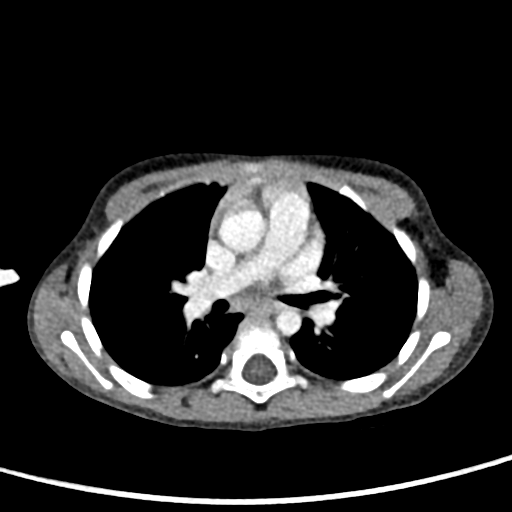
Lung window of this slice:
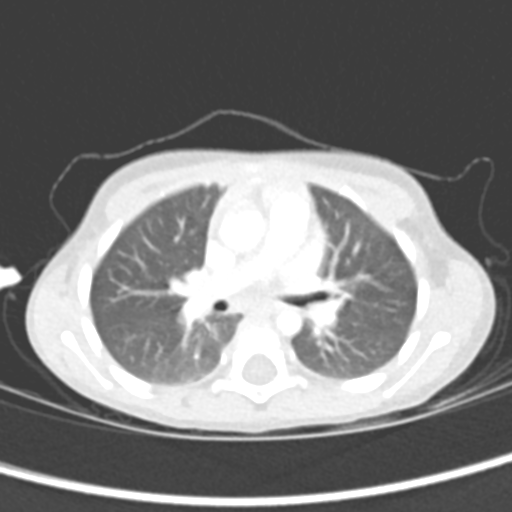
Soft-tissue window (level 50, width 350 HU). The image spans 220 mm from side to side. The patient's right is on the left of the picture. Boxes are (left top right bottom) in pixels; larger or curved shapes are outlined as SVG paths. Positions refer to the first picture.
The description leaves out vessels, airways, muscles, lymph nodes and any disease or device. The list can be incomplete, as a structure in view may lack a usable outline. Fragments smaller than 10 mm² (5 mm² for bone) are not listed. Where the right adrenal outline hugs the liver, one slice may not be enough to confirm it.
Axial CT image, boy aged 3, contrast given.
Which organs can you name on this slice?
Right lung, heart, thymus, esophagus, spinal canal and left lung.
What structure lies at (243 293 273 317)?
Esophagus.
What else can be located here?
Right lung: outline M212 185L220 190V195L207 225L203 263L180 277H171L166 292L185 299L177 318L183 327L180 345L184 350L196 324L203 326L214 340L218 338L216 325L208 319L213 314L239 315L240 318L231 338L219 349L217 362L208 371L170 382L143 379L112 356L94 324L90 306L94 271L120 233L145 210L189 188Z
Heart: outline M274 192L293 194L313 209L323 234V250L316 269L305 281L290 288L261 279L236 291H218L207 270L208 245L216 223L234 204Z
Thymus: (223 185 250 205)
Spinal canal: (246 359 273 383)
Left lung: outline M312 186L346 198L367 215L395 241L415 277V312L405 340L388 361L354 377H336L315 371L298 358L292 346V339L306 324L315 343L332 352L334 348L325 338L338 341L332 330L338 321V311L352 297L345 288L348 282L334 277L338 254L348 238L350 226L345 225L343 239L334 247L327 226L316 210Z; (318 293 327 299); (322 248 333 277)
Bones: outline M65 331H68L73 335L79 349L86 360L104 379L111 383V387H104L84 361L62 341L61 335Z; (78 266 91 305); (82 318 101 355); (98 221 121 253); outline M111 366H115L147 384L149 386L147 391L151 396L144 398L128 391L113 376L110 370Z; outline M253 327L263 331L269 330L275 335L278 342L277 348L283 354L285 371L296 378L295 384L277 391L262 402H256L232 389L219 387L215 390L213 387L219 380H225L230 376L233 366V355L239 348L240 336Z with a hole M255 352L264 353L271 359L278 370L276 378L262 386L249 384L240 375L245 361Z; (343 373 385 392); outline M440 331L449 334V341L430 352L414 372L390 396L386 397L383 393L400 381L411 370L425 353L434 335Z; (394 229 415 260); (399 332 419 363); (418 280 429 317)
Skin surface: outline M178 152L340 153L372 158L398 168L419 187L440 226L475 261L489 283L492 317L479 349L457 375L419 403L382 415L336 424L258 432L183 428L126 413L78 391L47 365L32 342L27 316L34 288L48 265L76 232L100 190L115 174L146 158Z